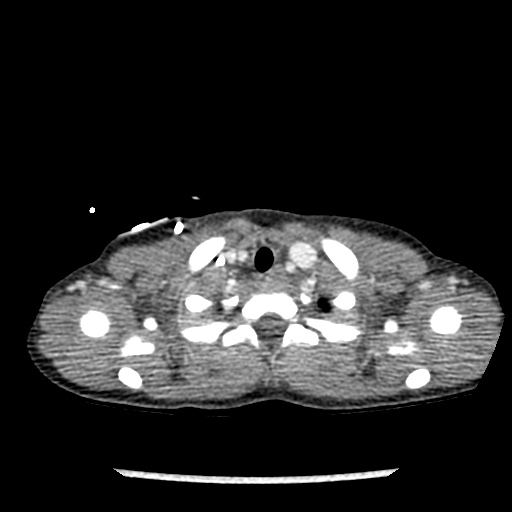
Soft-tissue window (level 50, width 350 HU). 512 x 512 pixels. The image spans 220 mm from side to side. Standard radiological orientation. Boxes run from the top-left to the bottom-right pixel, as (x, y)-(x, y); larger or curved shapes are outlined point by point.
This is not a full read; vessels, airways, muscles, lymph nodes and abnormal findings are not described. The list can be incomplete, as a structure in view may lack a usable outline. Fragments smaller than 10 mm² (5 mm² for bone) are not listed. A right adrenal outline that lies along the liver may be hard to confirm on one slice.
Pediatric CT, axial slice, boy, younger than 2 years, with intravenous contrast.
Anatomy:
Spinal canal: (258, 316)-(282, 340)
Esophagus: (267, 266)-(286, 283)
Bones: (80, 310)-(109, 337); (118, 367)-(141, 388); (121, 336)-(153, 356); (144, 318)-(156, 329); (182, 322)-(228, 342); (185, 295)-(211, 312); outline (214, 237) (220, 237) (223, 240) (223, 243) (204, 266) (197, 270) (192, 270) (189, 263) (192, 252) (201, 243); (222, 324)-(257, 346); (226, 298)-(237, 305); (242, 293)-(297, 319); (282, 323)-(318, 346); (302, 296)-(308, 302); outline (307, 318) (326, 320) (336, 324) (339, 323) (353, 326) (359, 333) (353, 339) (347, 341) (329, 341) (318, 329) (308, 324) (306, 319); outline (325, 239) (335, 240) (344, 245) (352, 252) (357, 260) (358, 265) (354, 277) (349, 279) (334, 264) (323, 246) (322, 241); (333, 291)-(355, 309); (385, 321)-(397, 332); (389, 342)-(415, 353); (406, 368)-(429, 388); (430, 306)-(461, 333)
Skin surface: outline (236, 209) (335, 214) (383, 222) (409, 233) (434, 252) (481, 276) (496, 294) (501, 322) (494, 347) (478, 380) (457, 397) (368, 412) (336, 413) (280, 402) (224, 410) (150, 412) (92, 403) (60, 388) (40, 372) (28, 350) (28, 334) (42, 300) (58, 281) (135, 226) (168, 217)